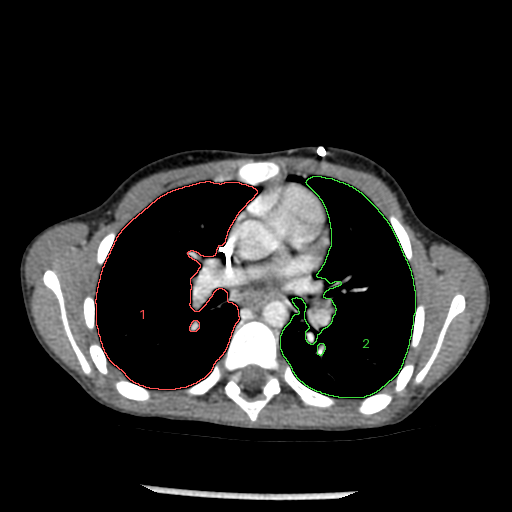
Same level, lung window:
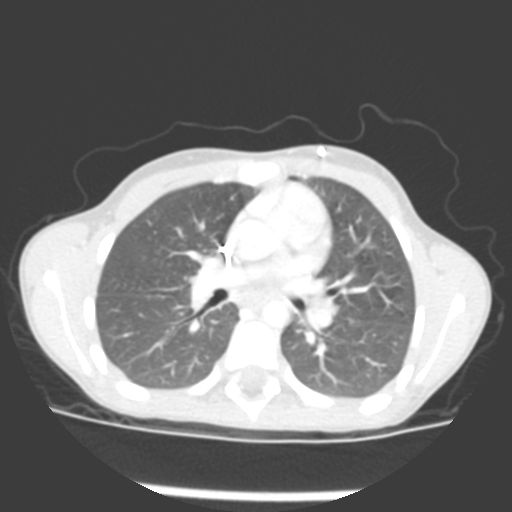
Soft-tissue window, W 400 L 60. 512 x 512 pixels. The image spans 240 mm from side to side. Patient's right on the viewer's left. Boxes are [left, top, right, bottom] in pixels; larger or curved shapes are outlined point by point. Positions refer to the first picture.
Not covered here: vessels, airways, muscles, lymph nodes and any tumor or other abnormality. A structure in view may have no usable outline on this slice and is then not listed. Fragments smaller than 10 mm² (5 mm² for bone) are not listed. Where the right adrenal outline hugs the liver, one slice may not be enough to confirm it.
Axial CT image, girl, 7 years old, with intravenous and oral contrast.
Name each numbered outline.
1: right lung
2: left lung
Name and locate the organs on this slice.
| Structure | Location |
|---|---|
| Spinal canal | [238, 363, 268, 392] |
| Right lung | outline 205,181 220,184 239,182 257,190 236,216 225,242 218,246 215,255 203,256 192,250 187,253 200,264 190,279 190,306 198,311 216,289 222,288 227,292 227,300 237,306 239,319 225,351 204,378 175,389 145,387 130,380 109,360 102,347 95,303 102,267 121,230 152,202 172,190 |
| Left lung | outline 312,176 348,184 378,209 391,226 413,278 415,313 401,368 379,390 364,397 338,397 308,387 296,377 280,349 282,330 299,312 291,299 301,298 305,303 304,318 309,326 305,338 312,344 317,334 331,322 336,309 323,294 341,283 329,283 316,276 331,245 331,229 322,201 305,182 |
| Heart | outline 282,182 305,188 322,205 327,228 323,251 315,266 292,283 244,285 232,277 228,268 226,241 246,207 261,193 |
| Esophagus | [239, 293, 260, 311] |
| Bones | outline 48,270 52,271 58,279 60,290 62,293 67,324 75,344 89,365 90,371 88,373 86,373 83,370 68,338 61,317 59,301 54,292 43,281 43,276; [83, 298, 94, 328]; [90, 345, 107, 373]; [97, 234, 114, 263]; [116, 381, 148, 400]; [189, 367, 219, 394]; [225, 322, 277, 369]; outline 272,378 275,378 277,380 279,391 270,397 258,412 254,420 252,420 249,415 226,393 225,388 227,384 230,381 233,381 240,390 238,395 245,401 255,402 265,400 266,396 263,390 266,384; [239, 163, 278, 184]; outline 287,368 289,368 292,375 298,382 308,389 327,397 332,402 327,406 315,406 306,403 301,396 286,381 284,374; [360, 394, 391, 414]; [390, 217, 411, 258]; [396, 365, 413, 391]; [412, 306, 424, 346]; outline 458,294 463,296 465,306 463,310 454,316 448,324 435,358 423,378 419,382 417,382 416,376 423,369 431,357 436,347 439,335 444,326 452,300 |
| Skin surface | outline 308,146 348,150 383,168 398,184 421,220 464,251 480,268 487,282 487,313 473,345 451,375 411,414 385,427 344,432 248,430 138,417 98,402 46,352 28,320 20,277 24,253 39,233 93,208 133,173 172,154 201,149 270,152 |